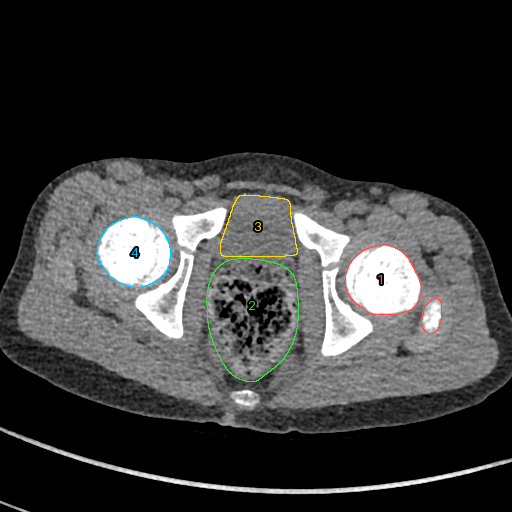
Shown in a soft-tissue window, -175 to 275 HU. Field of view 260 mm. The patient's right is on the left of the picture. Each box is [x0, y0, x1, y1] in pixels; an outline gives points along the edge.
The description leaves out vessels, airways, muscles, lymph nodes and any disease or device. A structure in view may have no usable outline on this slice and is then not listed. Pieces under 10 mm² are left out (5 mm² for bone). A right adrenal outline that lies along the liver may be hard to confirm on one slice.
Axial CT image, male, 8 years old.
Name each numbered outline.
1: left proximal femur
2: rectum
3: urinary bladder
4: right femoral head
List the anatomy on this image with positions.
Right femoral head: outline 131,216 144,218 157,225 165,234 170,247 169,266 166,272 156,281 142,287 127,286 112,279 100,264 96,254 98,241 106,228 118,220; about 10.6 cm² on this slice. Rectum: outline 236,258 280,264 293,274 297,288 298,320 293,342 284,358 256,381 239,379 226,369 215,349 207,322 206,298 210,278 220,264; about 23.9 cm² on this slice. Urinary bladder: outline 244,194 284,198 289,201 296,254 221,255 220,242 232,206 236,198; about 10.5 cm² on this slice. The left proximal femur is at outline 382,244 401,250 409,258 419,278 421,284 419,299 408,311 396,314 372,314 356,304 347,293 344,280 351,260 362,250; [421, 298, 441, 333]; about 12.6 cm² on this slice. Other bones: outline 181,251 192,255 193,260 181,311 183,332 180,337 176,338 169,337 160,331 136,307 135,301 140,294 154,290 167,282 176,273 180,264; [172, 207, 225, 250]; outline 296,213 301,213 326,229 348,237 349,240 344,246 339,259 336,262 330,262 323,266 322,259 318,251 314,248 306,247 301,242 298,237 294,219 294,215; outline 334,268 338,269 335,275 337,296 354,312 367,319 372,325 372,330 345,351 335,355 324,355 322,353 322,344 325,335 326,317 322,273 325,270 330,271. Outer skin contour at outline 243,152 288,156 344,178 422,191 462,211 483,239 501,292 510,305 510,383 469,408 417,423 339,433 264,433 159,419 114,409 60,389 1,355 1,280 14,261 32,205 54,178 74,166 106,158 189,162.